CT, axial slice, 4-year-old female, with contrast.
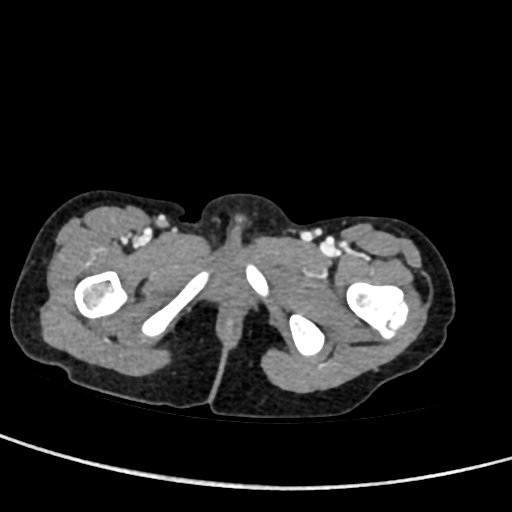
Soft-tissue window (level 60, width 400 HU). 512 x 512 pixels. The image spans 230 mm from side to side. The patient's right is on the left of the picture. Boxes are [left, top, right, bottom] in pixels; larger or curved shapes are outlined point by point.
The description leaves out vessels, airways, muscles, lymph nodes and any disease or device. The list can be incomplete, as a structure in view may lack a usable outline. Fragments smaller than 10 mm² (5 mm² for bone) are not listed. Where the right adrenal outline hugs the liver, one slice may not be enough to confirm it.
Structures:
| Structure | Location |
|---|---|
| Right proximal femur | [74, 271, 127, 317]; 3.8 cm² |
| Left proximal femur | [346, 282, 407, 339]; 4.9 cm² |
| Other bones | outline 201,272 207,273 207,279 197,293 178,311 161,332 153,336 145,334 142,330 142,326 144,323 172,301 188,283; [246, 265, 267, 295]; [289, 314, 324, 355] |
| Skin surface | outline 99,190 156,198 189,211 196,211 225,195 252,194 273,202 302,221 353,215 387,217 405,222 433,244 451,278 455,307 446,337 440,348 423,364 388,382 356,408 330,417 231,417 204,409 137,403 86,389 33,360 20,348 10,324 10,305 25,258 46,220 68,200 |